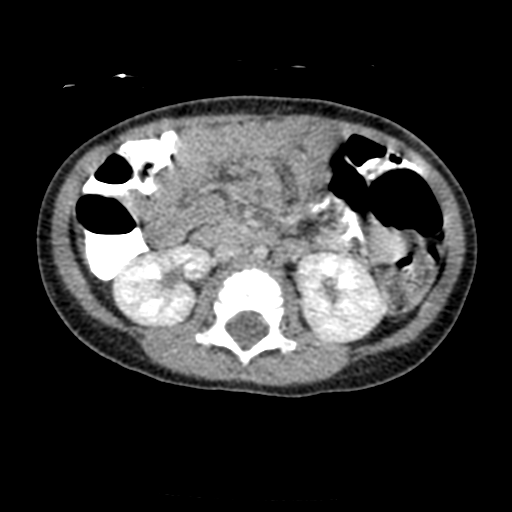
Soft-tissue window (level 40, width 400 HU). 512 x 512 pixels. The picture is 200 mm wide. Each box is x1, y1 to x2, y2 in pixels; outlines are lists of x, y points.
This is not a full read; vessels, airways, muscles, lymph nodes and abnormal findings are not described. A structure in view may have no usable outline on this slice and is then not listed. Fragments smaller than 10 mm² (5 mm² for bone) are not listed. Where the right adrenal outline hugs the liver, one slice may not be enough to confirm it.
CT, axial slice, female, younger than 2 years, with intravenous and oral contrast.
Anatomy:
Spinal canal at x1=229 y1=315 x2=263 y2=344. The liver is at x1=77 y1=229 x2=85 y2=260. Duodenum: x1=190 y1=223 x2=277 y2=244. Small intestine at outline [268, 119, 309, 120, 354, 130, 393, 148, 423, 172, 409, 165, 393, 165, 369, 178, 364, 195, 371, 234, 365, 246, 354, 256, 325, 249, 302, 254, 284, 251, 282, 231, 272, 215, 264, 207, 251, 203, 237, 204, 240, 219, 200, 225, 190, 229, 178, 243, 154, 247, 144, 231, 141, 211, 133, 197, 136, 194, 150, 196, 158, 190, 157, 177, 174, 159, 180, 132, 192, 126]. The large intestine is at outline [167, 130, 175, 131, 176, 145, 168, 165, 156, 176, 156, 188, 148, 194, 135, 192, 131, 195, 149, 247, 123, 263, 111, 278, 100, 279, 90, 270, 75, 211, 76, 199, 105, 156, 126, 142, 156, 137]; outline [394, 167, 410, 168, 427, 182, 439, 200, 446, 224, 445, 252, 435, 280, 412, 310, 398, 316, 389, 312, 377, 278, 360, 256, 373, 237, 366, 194, 368, 184, 378, 174]. Right kidney: outline [184, 245, 201, 248, 210, 258, 205, 274, 199, 279, 187, 281, 194, 291, 195, 299, 184, 319, 171, 325, 149, 326, 125, 315, 113, 294, 113, 283, 120, 269, 143, 254]. Left kidney at outline [314, 253, 350, 258, 374, 280, 385, 308, 377, 324, 364, 336, 348, 342, 330, 341, 314, 332, 306, 322, 300, 306, 296, 271, 300, 261]. Skeleton: outline [252, 268, 265, 272, 279, 286, 279, 295, 282, 299, 280, 307, 283, 313, 278, 329, 284, 338, 295, 342, 295, 347, 285, 351, 280, 347, 265, 349, 244, 363, 228, 347, 199, 342, 196, 340, 196, 335, 208, 331, 216, 323, 214, 304, 220, 300, 218, 294, 224, 286, 224, 281, 236, 272] with a hole [248, 309, 258, 311, 269, 324, 270, 330, 264, 338, 244, 352, 226, 332, 224, 324, 237, 312]. Outer skin contour: outline [225, 95, 315, 98, 375, 114, 419, 138, 456, 179, 474, 221, 477, 242, 475, 269, 455, 323, 440, 344, 417, 366, 372, 387, 309, 396, 281, 397, 200, 389, 167, 383, 103, 357, 83, 343, 60, 318, 44, 288, 36, 247, 42, 201, 59, 167, 89, 139, 122, 120, 176, 102].